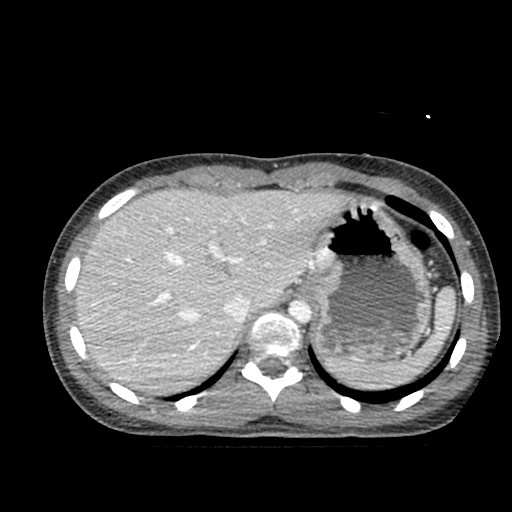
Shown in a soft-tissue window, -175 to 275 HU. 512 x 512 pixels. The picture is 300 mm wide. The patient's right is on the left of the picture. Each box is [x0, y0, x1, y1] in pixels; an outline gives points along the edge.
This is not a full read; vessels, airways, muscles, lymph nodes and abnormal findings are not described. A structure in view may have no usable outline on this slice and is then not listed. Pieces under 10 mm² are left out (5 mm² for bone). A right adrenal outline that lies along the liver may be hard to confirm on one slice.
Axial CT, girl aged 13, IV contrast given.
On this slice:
Liver: outline 172,188 196,189 216,198 270,190 291,194 336,193 353,198 319,227 311,243 307,266 290,281 275,302 252,311 254,298 240,290 223,303 222,311 244,328 231,353 209,376 185,391 152,394 116,380 94,360 84,341 75,294 86,255 103,225 133,202; about 122.6 cm² on this slice
Spinal canal: outline 271,355 277,356 284,365 284,371 279,376 270,377 264,375 262,372 262,362
Stomach: outline 357,198 377,205 395,222 419,258 430,291 429,318 420,337 403,353 382,361 356,362 321,355 315,345 316,303 308,277 310,251 326,221; about 53.3 cm² on this slice
Left lung: outline 318,367 342,389 339,389 328,382 320,373; outline 442,363 439,372 433,378 430,379 424,385 400,397 388,399 385,401 367,401 357,396 358,394 375,394 379,392 389,392 391,390 397,390 399,388 410,386 426,377; outline 391,196 394,198 398,198 420,210 430,220 431,226 393,207 387,201 387,199; about 4.4 cm² on this slice
Spleen: outline 445,286 451,286 455,290 453,322 442,348 418,376 394,387 366,390 339,382 324,367 321,360 323,356 352,363 394,362 409,358 434,332 435,299; about 13.6 cm² on this slice
Large intestine: outline 414,228 422,229 427,232 431,239 431,245 429,249 421,251 410,243 408,234; about 1.5 cm² on this slice
Skeleton: outline 75,257 79,259 80,268 75,285 68,291 65,286 65,275 69,263; outline 72,326 76,327 81,334 85,345 85,358 78,354 72,344 69,333; outline 127,190 134,190 135,193 125,203 109,215 102,218 98,216 100,210 109,200; outline 113,382 130,390 138,399 138,403 132,403 115,393 110,386 110,384; [175, 395, 197, 412]; outline 250,361 256,365 262,375 267,376 270,379 282,377 290,367 295,367 302,374 302,376 294,384 285,386 279,392 276,398 272,401 268,393 258,383 246,378 242,374 241,371 245,365; outline 270,312 278,313 290,319 297,326 299,331 298,345 285,356 275,354 267,354 263,356 254,349 252,344 252,327 254,323 259,317; [339, 396, 359, 412]; [395, 390, 423, 410]; outline 431,211 439,213 449,222 453,231 453,237 448,237 436,226 430,216; [450, 338, 466, 367]; outline 464,272 470,275 474,286 473,298 470,302 468,302 465,299 462,293 461,275
Outer skin contour: outline 327,152 374,154 427,170 455,192 483,237 497,281 500,329 482,375 456,415 442,427 427,428 417,434 331,437 225,436 205,432 137,434 107,427 87,415 58,378 42,326 42,290 48,259 61,230 81,202 113,174 161,156 228,153 270,159